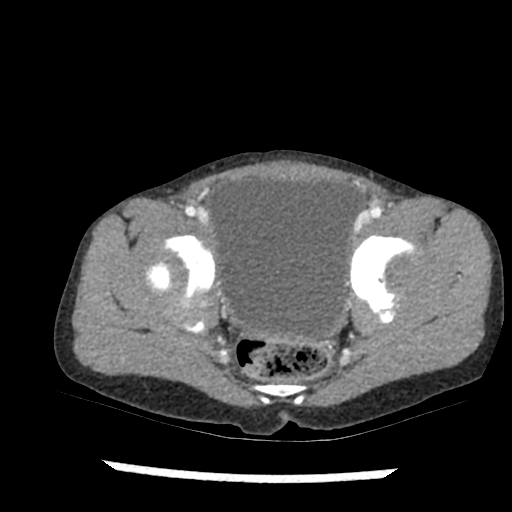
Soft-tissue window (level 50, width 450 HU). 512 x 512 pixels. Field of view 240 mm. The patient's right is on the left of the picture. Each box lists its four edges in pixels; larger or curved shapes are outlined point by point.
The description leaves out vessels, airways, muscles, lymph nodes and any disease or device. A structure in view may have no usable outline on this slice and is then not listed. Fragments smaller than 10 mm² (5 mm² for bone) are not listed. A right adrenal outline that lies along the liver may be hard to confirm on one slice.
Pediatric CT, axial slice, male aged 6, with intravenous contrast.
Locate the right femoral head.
At left=145, top=260, right=171, bottom=294; 1.6 cm².
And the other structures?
Urinary bladder: outline (250, 175) (293, 181) (342, 178) (359, 186) (367, 196) (367, 206) (360, 212) (351, 232) (345, 319) (340, 331) (329, 339) (290, 341) (265, 337) (242, 329) (227, 314) (213, 253) (206, 197) (218, 182); 47.3 cm²
Rectum: outline (244, 334) (291, 343) (328, 344) (334, 351) (333, 365) (326, 376) (314, 381) (268, 383) (252, 379) (240, 373) (233, 361) (234, 344); 8.8 cm²
Other bones: outline (177, 236) (194, 237) (210, 253) (213, 260) (214, 274) (210, 286) (206, 289) (197, 290) (190, 296) (186, 294) (189, 273) (188, 269) (180, 256) (166, 245) (166, 242) (170, 238); left=191, top=323, right=202, bottom=331; left=259, top=385, right=301, bottom=395; outline (371, 236) (400, 238) (412, 246) (410, 251) (404, 251) (392, 256) (383, 271) (382, 281) (393, 296) (391, 307) (393, 315) (388, 322) (384, 322) (369, 304) (355, 293) (351, 284) (352, 257) (356, 249)
Skin surface: outline (268, 150) (306, 151) (347, 160) (455, 202) (484, 221) (499, 249) (504, 307) (491, 353) (474, 380) (403, 411) (354, 427) (334, 431) (291, 427) (256, 435) (230, 427) (149, 413) (102, 396) (65, 373) (54, 347) (55, 319) (74, 257) (94, 221) (128, 197) (195, 168) (235, 154)